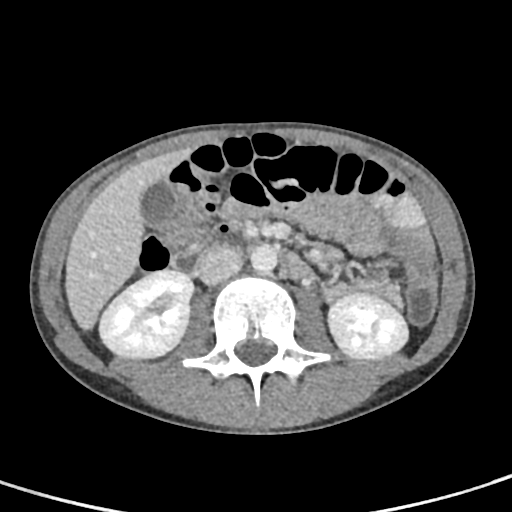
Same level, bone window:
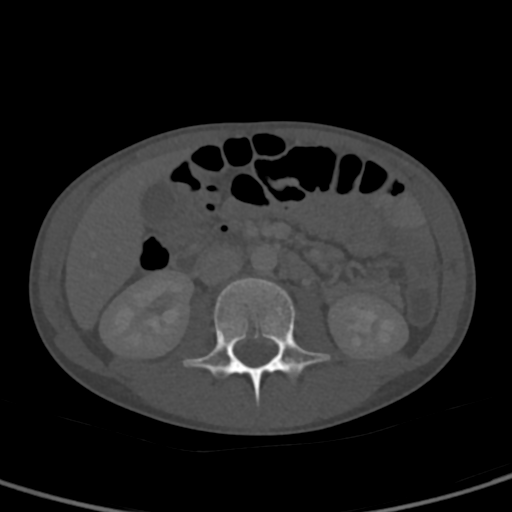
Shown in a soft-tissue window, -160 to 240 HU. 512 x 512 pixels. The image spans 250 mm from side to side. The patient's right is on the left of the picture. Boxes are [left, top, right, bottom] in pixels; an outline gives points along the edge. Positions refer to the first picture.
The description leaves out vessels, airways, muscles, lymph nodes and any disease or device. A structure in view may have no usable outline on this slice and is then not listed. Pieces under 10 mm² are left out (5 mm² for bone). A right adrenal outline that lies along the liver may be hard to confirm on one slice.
CT, axial slice, 9 y, boy, contrast given.
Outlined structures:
Liver: outline 188,148 190,151 186,157 140,190 137,216 142,225 142,235 137,262 128,277 104,302 93,325 82,327 72,312 66,281 70,244 84,212 104,188 129,169 158,156
Gallbladder: [139, 178, 176, 229]
Duodenum: outline 222,222 232,222 252,240 252,248 248,255 246,256 242,254 233,245 220,244 210,249 203,256 197,271 193,276 175,267 174,259 178,254 194,250 202,242 210,229 214,225
Small intestine: outline 300,143 338,146 377,160 396,172 423,210 436,259 418,240 391,225 382,225 379,229 386,250 379,255 362,258 354,256 346,245 320,238 282,218 218,220 218,209 229,195 228,184 239,171 248,168 257,158 279,158 291,146; [278, 248, 316, 279]; outline 370,267 386,270 389,272 389,279 401,299 403,312 401,312 392,303 383,297 366,289 359,289 345,293 329,303 325,301 321,292 322,286 329,283 352,283 361,281 366,278 367,269
Large intestine: outline 255,132 278,134 288,142 287,148 278,157 257,156 250,165 239,168 227,181 227,195 216,207 211,225 199,242 191,249 176,253 169,267 139,274 137,266 144,235 170,224 178,212 178,193 168,176 171,170 204,144; outline 384,227 395,229 411,238 426,252 433,263 436,274 436,303 431,318 424,325 414,325 407,317 407,296 402,262 389,250 382,235
Right kidney: outline 159,271 181,273 193,284 188,300 189,315 180,340 171,350 152,359 116,353 100,336 102,313 125,290
Left kidney: outline 356,292 369,293 383,299 404,318 408,327 408,337 398,351 382,359 359,361 338,347 329,327 329,309 338,299
Bones: outline 252,278 274,283 287,293 295,311 294,341 303,349 329,355 329,359 308,364 292,377 280,370 264,371 260,378 258,404 252,379 247,373 214,375 204,367 185,366 183,363 185,359 203,357 215,347 214,309 222,290 231,282 with a hole 250,333 261,334 278,346 278,352 267,363 257,367 244,364 233,352 234,345
Skin surface: outline 284,122 332,126 380,140 419,162 447,191 467,234 475,279 469,323 451,357 422,385 378,409 320,429 268,435 212,432 162,421 118,405 73,378 46,347 30,303 34,247 42,224 58,197 73,181 102,160 165,132 212,124 263,126